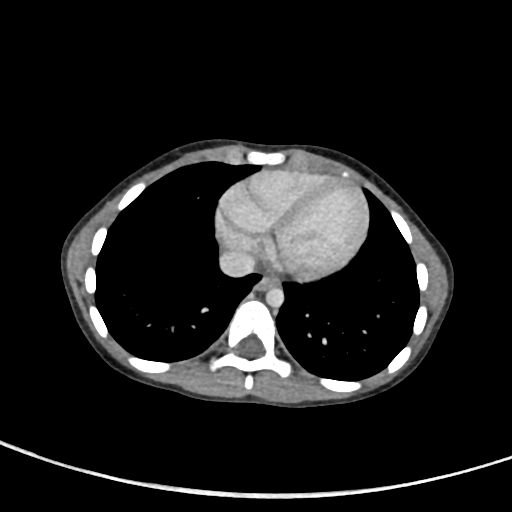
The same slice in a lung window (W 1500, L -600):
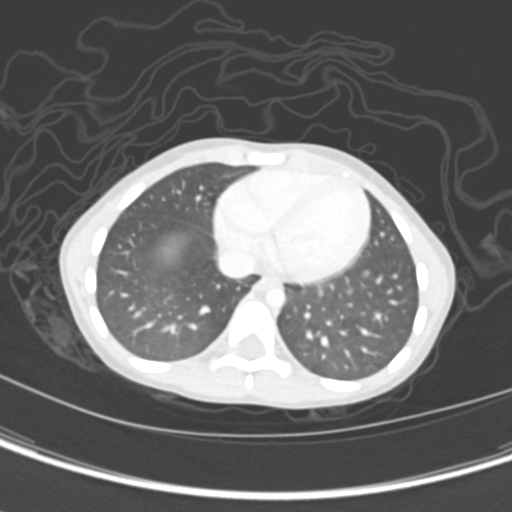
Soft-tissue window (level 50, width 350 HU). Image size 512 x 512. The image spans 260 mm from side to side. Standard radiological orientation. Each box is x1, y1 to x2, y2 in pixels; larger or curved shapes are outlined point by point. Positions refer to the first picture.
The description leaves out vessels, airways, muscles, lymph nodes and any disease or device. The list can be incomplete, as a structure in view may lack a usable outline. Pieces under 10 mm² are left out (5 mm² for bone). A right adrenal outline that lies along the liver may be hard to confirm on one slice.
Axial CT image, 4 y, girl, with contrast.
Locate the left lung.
Outline [369, 193, 387, 211, 409, 249, 415, 265, 417, 310, 405, 344, 384, 367, 360, 379, 323, 377, 307, 369, 290, 352, 278, 330, 276, 319, 286, 302, 284, 285, 288, 282, 319, 287, 355, 262, 370, 231].
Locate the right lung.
Outline [204, 162, 255, 167, 228, 185, 217, 198, 213, 209, 212, 238, 217, 267, 222, 274, 236, 279, 256, 274, 259, 278, 236, 305, 225, 328, 202, 351, 173, 361, 145, 359, 116, 339, 98, 308, 98, 257, 116, 219, 148, 187, 175, 170].
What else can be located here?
- Heart: outline [261, 170, 338, 176, 352, 180, 360, 188, 367, 202, 369, 224, 364, 240, 346, 265, 329, 275, 303, 283, 257, 272, 234, 277, 221, 270, 214, 225, 218, 201, 229, 187]
- Spinal canal: x1=238 y1=340 x2=259 y2=358
- Esophagus: x1=254 y1=277 x2=280 y2=293
- Bones: x1=85 y1=268 x2=95 y2=292; x1=90 y1=307 x2=106 y2=336; x1=91 y1=228 x2=106 y2=254; x1=118 y1=184 x2=144 y2=209; x1=129 y1=358 x2=168 y2=372; outline [250, 301, 261, 303, 269, 313, 274, 327, 273, 355, 279, 361, 289, 365, 289, 372, 286, 376, 282, 376, 273, 369, 265, 368, 242, 370, 231, 365, 212, 368, 217, 360, 228, 354, 233, 354, 248, 361, 259, 359, 266, 354, 263, 342, 253, 330, 233, 346, 229, 344, 229, 330, 236, 313, 243, 304]; x1=245 y1=376 x2=252 y2=388; x1=249 y1=152 x2=282 y2=164; x1=321 y1=379 x2=359 y2=392; x1=388 y1=348 x2=410 y2=372; x1=392 y1=212 x2=411 y2=242; x1=414 y1=307 x2=426 y2=334; x1=417 y1=264 x2=428 y2=290
- Skin surface: outline [204, 140, 304, 144, 342, 152, 375, 172, 416, 213, 449, 257, 453, 289, 443, 321, 429, 349, 407, 376, 379, 393, 346, 403, 282, 407, 203, 400, 154, 387, 124, 375, 97, 353, 78, 325, 62, 278, 61, 254, 68, 234, 86, 212, 133, 172, 175, 148]